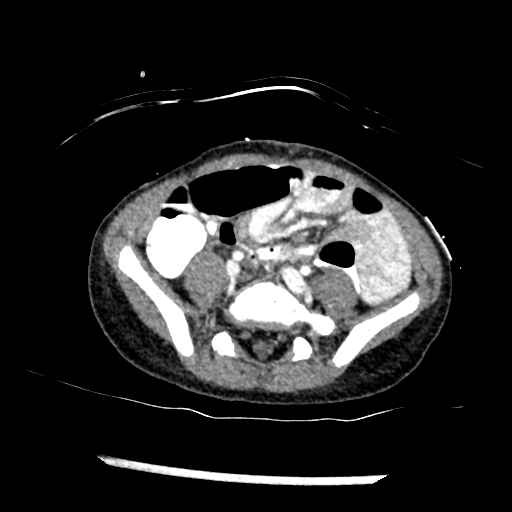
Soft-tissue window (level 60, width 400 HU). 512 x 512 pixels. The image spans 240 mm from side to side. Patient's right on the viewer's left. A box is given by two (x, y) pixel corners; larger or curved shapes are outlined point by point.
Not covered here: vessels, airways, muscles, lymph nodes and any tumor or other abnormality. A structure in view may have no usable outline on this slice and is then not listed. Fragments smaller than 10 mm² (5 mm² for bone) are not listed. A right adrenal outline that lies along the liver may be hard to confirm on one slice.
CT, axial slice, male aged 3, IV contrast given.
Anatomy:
Large bowel: outline (248, 163) (296, 164) (305, 172) (304, 180) (293, 186) (287, 195) (245, 211) (235, 220) (235, 235) (253, 251) (259, 269) (256, 272) (249, 270) (244, 265) (246, 254) (240, 249) (220, 245) (215, 233) (190, 259) (179, 279) (172, 281) (161, 276) (147, 257) (145, 243) (162, 200) (176, 186) (182, 184) (187, 187) (196, 176); outline (336, 238) (350, 242) (355, 248) (355, 265) (360, 285) (359, 291) (356, 289) (354, 280) (348, 272) (334, 266) (319, 267) (314, 263) (314, 255) (318, 246) (324, 241). The small bowel is at outline (311, 168) (368, 190) (388, 207) (405, 237) (411, 257) (412, 278) (406, 290) (375, 305) (364, 302) (360, 295) (357, 248) (342, 237) (322, 240) (306, 258) (290, 258) (277, 264) (260, 261) (254, 249) (238, 237) (236, 223) (242, 215) (290, 196) (292, 190) (305, 181) (307, 170). The bone is at outline (124, 246) (131, 248) (140, 265) (152, 281) (183, 312) (193, 347) (193, 351) (189, 356) (183, 355) (177, 349) (167, 324) (153, 300) (135, 281) (119, 268) (119, 253); (212, 332)-(235, 356); outline (264, 282) (268, 282) (292, 295) (310, 313) (329, 317) (334, 324) (333, 329) (328, 334) (321, 334) (306, 321) (297, 320) (286, 325) (275, 321) (237, 319) (229, 310) (235, 299); (292, 337)-(312, 360); outline (413, 293) (417, 294) (419, 302) (417, 307) (411, 313) (392, 320) (379, 329) (346, 364) (338, 367) (333, 362) (332, 360) (336, 352) (354, 327) (357, 327) (388, 310) (392, 310). Body surface (skin): outline (247, 139) (294, 142) (337, 154) (406, 200) (428, 219) (441, 236) (451, 265) (447, 314) (420, 362) (392, 387) (368, 397) (323, 405) (274, 406) (215, 399) (187, 391) (140, 370) (114, 348) (100, 327) (90, 302) (88, 263) (94, 236) (107, 214) (126, 195) (148, 181) (214, 147).